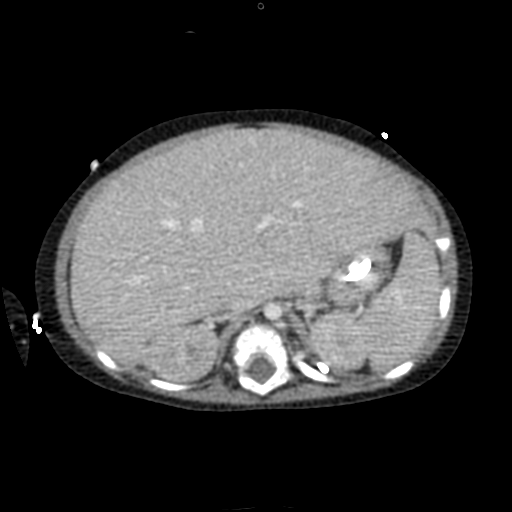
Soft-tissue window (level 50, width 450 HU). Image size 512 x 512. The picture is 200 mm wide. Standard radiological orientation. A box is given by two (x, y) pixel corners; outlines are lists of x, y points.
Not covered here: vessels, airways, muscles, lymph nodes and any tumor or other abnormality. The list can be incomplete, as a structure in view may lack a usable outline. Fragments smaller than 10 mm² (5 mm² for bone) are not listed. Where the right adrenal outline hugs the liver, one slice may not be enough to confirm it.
Transverse CT slice, female, younger than 2 years, with intravenous contrast.
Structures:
- Liver: outline (243, 128) (276, 128) (306, 134) (389, 166) (416, 190) (431, 221) (435, 242) (419, 229) (409, 228) (393, 240) (362, 245) (341, 259) (304, 295) (265, 299) (247, 309) (223, 309) (178, 325) (146, 346) (141, 355) (143, 369) (129, 368) (101, 349) (81, 328) (73, 312) (70, 266) (82, 218) (105, 185) (128, 167) (190, 140)
- Right kidney: outline (189, 324) (204, 326) (216, 337) (216, 356) (211, 369) (204, 376) (187, 382) (167, 381) (153, 374) (146, 367) (143, 359) (149, 346) (168, 332)
- Right adrenal gland: (201, 310)-(242, 329)
- Spinal canal: (246, 354)-(274, 380)
- Left adrenal gland: (296, 300)-(330, 327)
- Left kidney: outline (335, 310) (352, 311) (362, 325) (367, 354) (363, 365) (357, 369) (341, 370) (328, 365) (317, 355) (312, 346) (309, 335) (313, 323) (320, 316)
- Stomach: outline (370, 245) (382, 245) (389, 251) (391, 272) (388, 279) (355, 305) (334, 305) (326, 297) (326, 278) (349, 255)
- Spleen: outline (407, 231) (421, 234) (437, 259) (437, 314) (433, 327) (415, 351) (389, 369) (372, 372) (368, 338) (360, 316) (396, 274)
- Skeleton: (97, 351)-(115, 368); (151, 380)-(184, 390); outline (255, 326) (272, 330) (279, 337) (285, 351) (285, 369) (289, 375) (284, 382) (263, 394) (244, 387) (241, 384) (238, 379) (238, 366) (234, 358) (238, 350) (236, 343) (239, 337) (243, 332) with a hole (256, 351) (264, 351) (277, 368) (275, 373) (263, 384) (255, 382) (244, 372) (253, 359) (250, 355); outline (297, 356) (301, 356) (299, 359) (302, 362) (325, 376) (327, 380) (317, 380) (306, 375) (297, 364) (294, 358); (385, 362)-(411, 377); (436, 238)-(449, 250); (439, 288)-(450, 317)
- Outer skin contour: outline (258, 108) (305, 110) (356, 124) (401, 154) (452, 205) (469, 244) (472, 292) (459, 344) (434, 376) (401, 393) (340, 406) (248, 411) (189, 410) (100, 387) (72, 370) (43, 340) (18, 329) (12, 307) (30, 292) (38, 253) (48, 227) (99, 160) (139, 132) (173, 118) (209, 111)